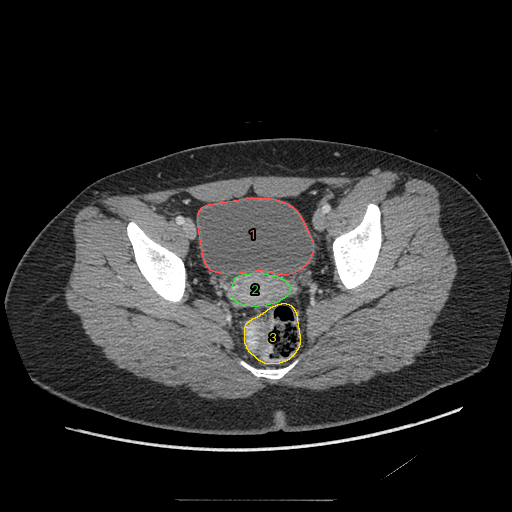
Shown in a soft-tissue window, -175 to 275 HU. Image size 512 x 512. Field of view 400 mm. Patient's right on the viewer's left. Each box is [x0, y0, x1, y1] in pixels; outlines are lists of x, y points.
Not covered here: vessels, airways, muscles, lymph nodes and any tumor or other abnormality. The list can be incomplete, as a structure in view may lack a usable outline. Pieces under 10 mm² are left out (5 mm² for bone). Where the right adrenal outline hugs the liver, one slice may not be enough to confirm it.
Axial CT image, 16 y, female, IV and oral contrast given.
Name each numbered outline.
1: urinary bladder
2: uterus and cervix
3: rectum
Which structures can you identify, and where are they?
Urinary bladder: outline 245,198 279,200 299,213 313,241 313,252 305,266 289,274 261,270 220,273 206,266 197,227 198,211 208,204
Rectum: outline 281,303 291,305 296,312 300,344 289,359 279,363 264,363 246,348 244,327 252,318
Uterus and cervix: outline 250,273 263,273 282,278 289,284 290,291 287,296 279,301 266,305 251,306 238,303 232,298 231,295 232,283 235,277
Skeleton: outline 130,222 133,222 151,240 174,253 182,261 185,270 185,285 184,292 178,301 173,302 162,297 140,271 135,260 133,246 127,234 127,227; outline 242,361 257,370 278,370 286,368 294,362 295,364 280,378 273,379 255,375 249,369 241,364; outline 369,204 374,204 380,212 380,248 369,276 354,288 347,288 337,272 333,243 336,238 351,231 361,223
Outer skin contour: outline 267,138 324,140 389,152 438,170 471,193 511,253 509,296 497,338 484,367 474,375 398,411 369,421 310,433 280,430 253,437 190,435 136,425 85,409 40,387 30,375 14,338 6,310 6,293 20,260 44,227 83,190 116,172 199,146